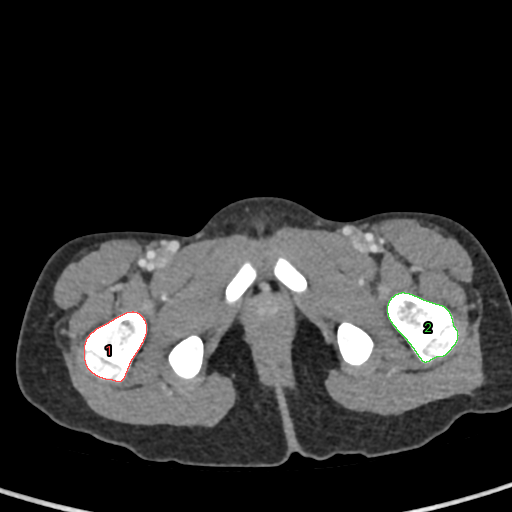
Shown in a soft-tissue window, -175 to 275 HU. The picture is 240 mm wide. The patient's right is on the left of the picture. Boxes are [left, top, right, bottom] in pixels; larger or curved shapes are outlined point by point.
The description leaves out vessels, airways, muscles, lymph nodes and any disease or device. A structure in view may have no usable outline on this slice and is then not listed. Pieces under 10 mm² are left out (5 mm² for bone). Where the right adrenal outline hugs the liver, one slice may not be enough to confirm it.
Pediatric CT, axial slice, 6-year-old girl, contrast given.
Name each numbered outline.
1: upper right femur
2: upper left femur
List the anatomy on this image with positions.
[{"structure": "upper right femur", "location": ["outline 132,311 139,313 145,320 146,334 131,360 124,378 121,381 115,381 95,375 87,368 84,360 86,338 96,328"]},
{"structure": "upper left femur", "location": ["outline 401,292 442,305 449,311 458,335 455,344 445,355 437,356 426,362 422,361 392,324 388,317 387,305 391,297"]},
{"structure": "remaining bones", "location": ["outline 193,335 197,336 201,340 203,345 202,362 198,372 193,377 184,378 174,371 168,358 172,350 179,343", "outline 246,263 248,263 255,271 255,277 236,300 229,302 226,298 226,288 242,266", "outline 280,258 286,260 303,276 306,281 306,287 304,290 299,292 294,291 276,276 274,273 274,268", "outline 344,322 350,323 363,331 370,338 373,344 368,358 359,365 353,365 348,363 343,358 340,351 337,341 337,334 338,328"]},
{"structure": "body surface (skin)", "location": ["outline 253,197 286,199 322,216 339,220 386,212 435,214 469,231 510,289 510,410 464,417 423,447 394,457 297,458 272,467 194,467 144,459 69,429 45,415 27,399 16,375 18,337 34,285 47,261 59,248 76,238 103,232 189,233 224,207"]}]